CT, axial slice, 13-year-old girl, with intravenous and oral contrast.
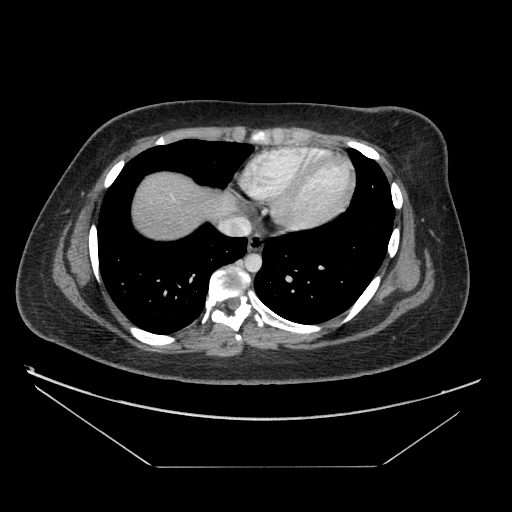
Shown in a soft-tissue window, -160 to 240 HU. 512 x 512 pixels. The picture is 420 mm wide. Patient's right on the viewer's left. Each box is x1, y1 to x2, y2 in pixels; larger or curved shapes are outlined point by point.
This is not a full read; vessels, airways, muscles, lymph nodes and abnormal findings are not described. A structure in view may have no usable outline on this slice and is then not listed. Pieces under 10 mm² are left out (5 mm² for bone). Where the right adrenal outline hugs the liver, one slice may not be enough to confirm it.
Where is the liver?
Outline [156, 172, 176, 173, 190, 178, 199, 186, 229, 191, 237, 200, 238, 211, 218, 222, 206, 220, 175, 239, 148, 237, 135, 228, 131, 207, 140, 183].
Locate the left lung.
Outline [350, 149, 373, 160, 389, 185, 394, 214, 385, 255, 365, 288, 345, 310, 318, 323, 292, 321, 273, 311, 254, 288, 254, 279, 262, 267, 262, 251, 270, 238, 318, 228, 332, 222, 348, 208, 356, 188, 356, 169, 348, 152] with a hole [286, 274, 293, 278, 291, 283, 284, 279].
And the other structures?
- Right lung: outline [181, 140, 236, 142, 249, 144, 253, 150, 223, 187, 200, 183, 186, 173, 171, 169, 147, 173, 136, 185, 129, 203, 132, 228, 152, 242, 176, 242, 208, 224, 225, 236, 244, 238, 247, 242, 240, 257, 212, 271, 203, 307, 190, 323, 170, 333, 154, 333, 133, 323, 106, 288, 98, 256, 98, 220, 108, 189, 133, 158, 155, 146] with a hole [192, 273, 196, 275, 189, 284, 187, 279]
- Spinal canal: x1=227 y1=298 x2=239 y2=309
- Heart: outline [281, 146, 327, 148, 349, 158, 355, 179, 350, 199, 340, 213, 312, 227, 284, 229, 273, 222, 264, 201, 245, 193, 238, 177, 247, 161, 263, 150]
- Esophagus: x1=248 y1=234 x2=263 y2=251
- Left breast: outline [367, 107, 404, 108, 428, 119, 443, 139, 446, 154, 443, 172, 433, 178, 413, 177, 404, 172, 383, 148, 360, 136, 350, 123, 350, 119, 359, 110]
- Bones: x1=89 y1=226 x2=97 y2=277; outline [121, 161, 123, 162, 121, 169, 113, 181, 108, 186, 106, 186, 104, 184, 106, 176, 110, 170]; outline [133, 328, 151, 334, 167, 336, 172, 338, 173, 340, 167, 344, 149, 344, 138, 339, 132, 333]; x1=157 y1=138 x2=163 y2=143; outline [217, 271, 223, 272, 218, 278, 219, 280, 221, 280, 221, 287, 223, 289, 235, 291, 236, 294, 231, 297, 222, 299, 220, 301, 217, 300, 210, 307, 205, 321, 202, 322, 207, 311, 206, 302, 209, 298, 210, 279, 212, 275]; outline [250, 291, 267, 308, 281, 318, 296, 324, 316, 326, 318, 329, 316, 331, 307, 333, 298, 333, 271, 325, 263, 320, 262, 324, 259, 325, 256, 319, 256, 315, 260, 319, 262, 316, 253, 306, 249, 308, 248, 314, 243, 319, 237, 330, 223, 323, 215, 322, 211, 318, 213, 312, 216, 310, 222, 312, 226, 317, 234, 316, 235, 311, 239, 307, 241, 298, 243, 296, 246, 298, 245, 302, 251, 306, 252, 302, 248, 294]; x1=239 y1=272 x2=249 y2=281; x1=254 y1=132 x2=263 y2=139; outline [377, 277, 379, 278, 379, 283, 373, 295, 356, 314, 345, 321, 357, 300, 370, 283]; outline [349, 142, 361, 143, 372, 148, 377, 153, 378, 157, 376, 159, 366, 156, 358, 149, 350, 146, 348, 144]; x1=388 y1=229 x2=399 y2=256; x1=392 y1=183 x2=402 y2=207
- Skin surface: outline [178, 100, 398, 106, 414, 110, 433, 122, 445, 140, 449, 189, 469, 265, 465, 308, 445, 342, 414, 363, 376, 375, 307, 385, 216, 387, 151, 379, 113, 369, 34, 333, 18, 310, 16, 277, 32, 227, 54, 187, 86, 140, 105, 122, 135, 108]